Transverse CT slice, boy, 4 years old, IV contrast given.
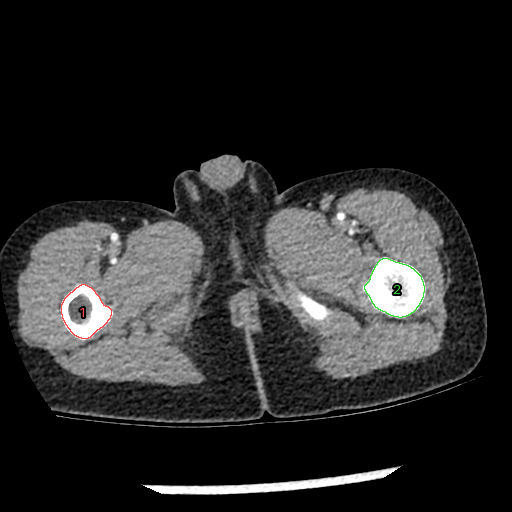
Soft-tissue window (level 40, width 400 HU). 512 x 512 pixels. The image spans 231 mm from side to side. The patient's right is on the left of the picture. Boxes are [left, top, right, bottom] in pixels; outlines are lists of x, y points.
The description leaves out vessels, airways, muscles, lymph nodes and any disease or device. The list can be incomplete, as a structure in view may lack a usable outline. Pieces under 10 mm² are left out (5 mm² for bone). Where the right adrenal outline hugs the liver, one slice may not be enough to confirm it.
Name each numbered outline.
1: right proximal femur
2: left proximal femur
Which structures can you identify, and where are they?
Right proximal femur: outline 81,284 91,287 99,296 103,304 111,309 111,315 107,322 88,338 81,338 74,335 65,324 61,314 61,304 64,298; 3.9 cm²
Left proximal femur: outline 382,258 406,264 421,276 424,285 423,297 416,309 406,316 393,316 378,309 374,306 364,289 364,285 369,280 375,265; 5.3 cm²
Other bones: [300, 296, 327, 319]
Skin surface: outline 223,156 251,161 287,185 347,170 394,168 416,174 436,186 461,218 479,269 485,302 486,338 475,366 452,383 392,403 313,417 268,417 228,425 90,417 66,413 51,405 26,366 1,302 1,242 29,217 55,204 82,200 163,204 183,174